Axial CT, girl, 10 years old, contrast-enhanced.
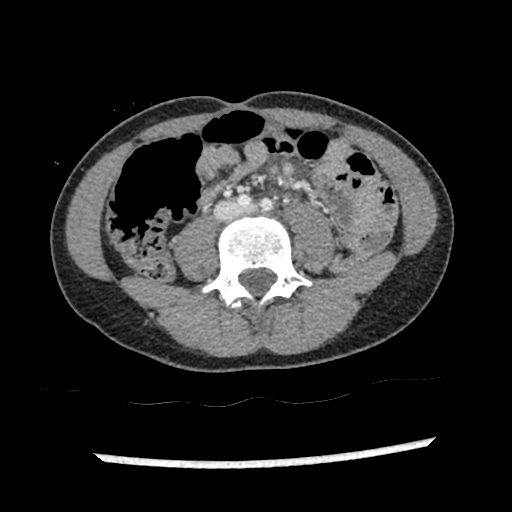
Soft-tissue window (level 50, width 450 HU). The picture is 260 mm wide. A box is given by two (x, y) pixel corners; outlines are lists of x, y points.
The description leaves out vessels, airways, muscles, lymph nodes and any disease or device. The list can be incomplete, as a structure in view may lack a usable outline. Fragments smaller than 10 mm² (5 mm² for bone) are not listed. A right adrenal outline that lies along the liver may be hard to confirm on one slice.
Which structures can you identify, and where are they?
- Large intestine: outline (237, 109) (260, 113) (265, 119) (263, 130) (242, 143) (214, 143) (203, 148) (195, 165) (203, 184) (199, 209) (182, 223) (170, 223) (165, 228) (165, 241) (175, 267) (174, 280) (166, 283) (138, 274) (113, 248) (106, 233) (107, 202) (122, 163) (141, 144) (197, 131) (210, 119); (329, 253)-(363, 274); 32.1 cm²
- Small intestine: outline (269, 119) (325, 130) (369, 154) (376, 168) (393, 187) (398, 200) (395, 228) (382, 250) (365, 255) (344, 247) (333, 211) (312, 185) (312, 171) (321, 162) (296, 155) (272, 157) (238, 182) (229, 182) (215, 196) (211, 212) (201, 212) (204, 190) (231, 176) (235, 168) (232, 162) (224, 163) (217, 175) (206, 181) (198, 169) (204, 150) (213, 145) (246, 144) (264, 132); 28.9 cm²
- Bones: outline (264, 217) (275, 220) (283, 227) (289, 239) (291, 264) (311, 285) (298, 285) (288, 297) (275, 295) (261, 303) (277, 281) (277, 274) (269, 268) (259, 266) (245, 268) (238, 274) (238, 282) (251, 296) (234, 299) (232, 303) (238, 301) (238, 306) (227, 304) (217, 288) (204, 292) (202, 289) (220, 273) (219, 241) (222, 232) (230, 224) (244, 218)
- Skin surface: outline (277, 91) (314, 94) (361, 110) (398, 132) (433, 167) (451, 204) (453, 239) (445, 273) (425, 308) (400, 332) (364, 351) (302, 367) (233, 372) (192, 371) (159, 363) (119, 345) (84, 320) (71, 307) (56, 278) (50, 231) (60, 192) (85, 153) (116, 125) (161, 102) (206, 96) (239, 105) (260, 94)